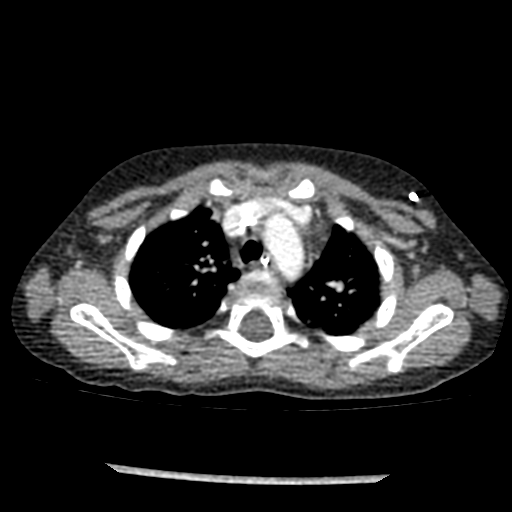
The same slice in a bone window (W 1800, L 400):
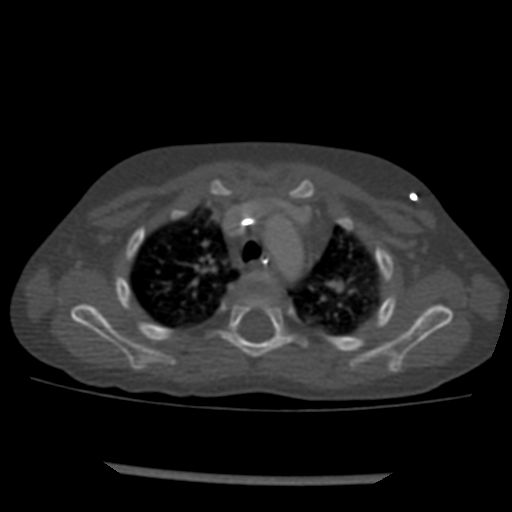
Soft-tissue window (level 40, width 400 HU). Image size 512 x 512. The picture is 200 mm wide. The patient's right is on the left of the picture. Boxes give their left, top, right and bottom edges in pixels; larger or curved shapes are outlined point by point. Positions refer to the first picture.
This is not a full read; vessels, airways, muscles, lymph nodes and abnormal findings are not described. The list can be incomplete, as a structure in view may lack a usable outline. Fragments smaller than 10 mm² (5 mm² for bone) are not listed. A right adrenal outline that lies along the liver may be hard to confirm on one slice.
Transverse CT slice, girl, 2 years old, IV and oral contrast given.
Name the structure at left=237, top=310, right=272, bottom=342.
Spinal canal.
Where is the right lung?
Outline (197, 209) (207, 210) (208, 220) (220, 228) (228, 254) (223, 263) (229, 263) (239, 274) (225, 286) (219, 305) (211, 316) (199, 323) (168, 327) (153, 319) (140, 305) (130, 285) (130, 273) (140, 247) (151, 233) (188, 217) with a hole (207, 253) (214, 258) (218, 270) (214, 274) (199, 274) (192, 265); 12.8 cm².
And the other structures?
- Left lung: outline (336, 226) (353, 236) (365, 249) (375, 265) (376, 274) (375, 282) (370, 288) (376, 301) (351, 331) (337, 334) (318, 323) (314, 315) (300, 317) (289, 294) (320, 259) with a hole (350, 275) (354, 277) (352, 284) (358, 289) (357, 294) (337, 294) (323, 284) (333, 277) (345, 280); 8.0 cm²
- Esophagus: left=260, top=251, right=273, bottom=270
- Bones: outline (80, 304) (88, 304) (95, 307) (112, 328) (121, 336) (170, 356) (175, 360) (175, 363) (154, 361) (148, 362) (140, 369) (133, 368) (126, 354) (117, 345) (107, 339) (99, 338) (100, 335) (95, 331) (72, 319) (70, 315) (71, 309); left=115, top=276, right=130, bottom=308; left=125, top=227, right=145, bottom=259; left=139, top=322, right=169, bottom=341; left=171, top=210, right=184, bottom=217; outline (258, 298) (261, 300) (267, 298) (267, 303) (270, 307) (278, 307) (281, 311) (284, 331) (287, 334) (295, 334) (297, 336) (295, 338) (296, 340) (306, 340) (307, 346) (304, 347) (299, 343) (292, 341) (267, 351) (264, 354) (252, 356) (222, 338) (219, 334) (209, 335) (215, 331) (221, 330) (235, 333) (242, 338) (255, 343) (271, 339) (275, 335) (275, 330) (269, 316) (259, 306) (253, 307) (247, 311) (234, 330) (229, 326) (232, 307) (234, 305) (237, 304) (241, 306) (245, 304) (246, 300); left=210, top=179, right=231, bottom=195; left=220, top=303, right=225, bottom=311; left=288, top=307, right=295, bottom=316; left=289, top=179, right=313, bottom=198; left=329, top=336, right=363, bottom=351; left=337, top=217, right=353, bottom=229; outline (439, 304) (451, 310) (453, 313) (451, 321) (429, 334) (408, 350) (397, 371) (394, 372) (389, 370) (388, 363) (391, 358) (387, 354) (379, 354) (370, 357) (353, 367) (349, 364) (349, 362) (359, 354) (394, 340) (400, 334) (407, 331) (426, 309) (430, 306); left=374, top=248, right=393, bottom=280; left=377, top=295, right=395, bottom=327
- Skin surface: outline (226, 142) (285, 142) (339, 148) (380, 158) (416, 178) (510, 287) (507, 299) (510, 307) (487, 356) (454, 379) (415, 395) (367, 401) (310, 401) (264, 393) (186, 397) (100, 387) (76, 379) (31, 353) (20, 340) (12, 321) (16, 287) (34, 253) (94, 183) (121, 162) (143, 152) (170, 146)